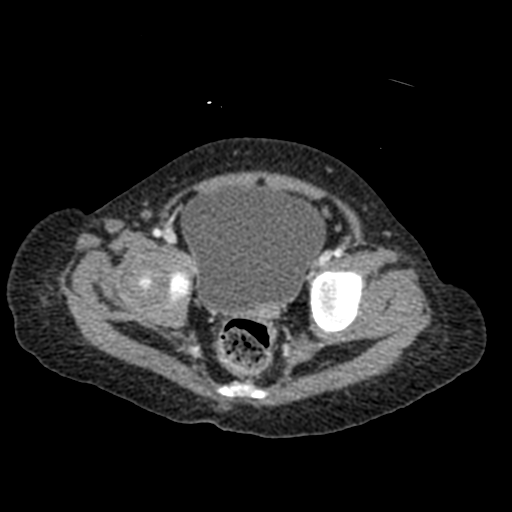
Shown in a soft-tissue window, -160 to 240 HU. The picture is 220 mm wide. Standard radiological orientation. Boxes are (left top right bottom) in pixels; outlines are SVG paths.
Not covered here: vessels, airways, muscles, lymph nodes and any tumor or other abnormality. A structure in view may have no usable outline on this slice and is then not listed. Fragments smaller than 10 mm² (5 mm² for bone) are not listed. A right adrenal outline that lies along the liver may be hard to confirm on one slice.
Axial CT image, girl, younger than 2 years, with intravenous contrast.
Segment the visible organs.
The upper right femur is at (139 277 151 287). Bladder: outline M231 185L286 192L308 203L321 216L325 226L321 245L290 301L261 299L250 304L244 314L215 311L203 304L198 289L196 261L182 229L181 217L193 197Z. Rectum at outline M234 315L267 320L275 327L276 340L272 360L264 370L254 375H236L226 369L218 359L216 339L219 328L225 319Z. Uterus with cervix: (247 301 289 317). Remaining bones at (171 273 187 297); (219 385 265 397); outline M324 272H352L361 279L357 312L344 328L336 331L324 330L313 317L311 306L312 285L314 280Z. Body surface (skin) at outline M232 137H266L302 143L334 156L358 173L415 238L435 269L467 292L477 304L486 336L483 351L474 365L420 399L365 423L325 434L271 438L163 417L99 388L60 375L33 357L16 335L3 294L15 253L32 227L59 210L99 206L177 156L200 145Z.